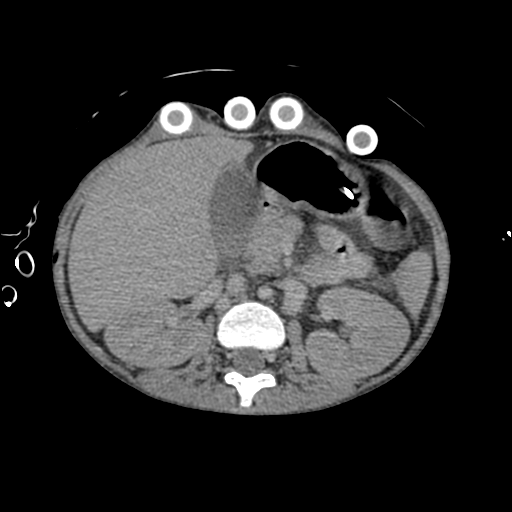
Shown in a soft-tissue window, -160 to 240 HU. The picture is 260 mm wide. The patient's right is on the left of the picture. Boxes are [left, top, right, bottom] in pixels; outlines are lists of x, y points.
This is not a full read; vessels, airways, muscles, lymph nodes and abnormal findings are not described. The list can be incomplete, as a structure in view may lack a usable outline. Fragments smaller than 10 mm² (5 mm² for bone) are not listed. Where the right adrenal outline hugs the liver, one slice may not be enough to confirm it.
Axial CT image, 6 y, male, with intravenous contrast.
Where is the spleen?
Outline 420,249 429,254 431,258 432,271 429,288 423,304 417,312 412,314 402,299 394,283 393,276 402,262 412,252.
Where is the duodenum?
Outline 262,196 284,207 286,212 284,215 276,220 270,221 265,226 262,234 255,245 252,258 249,261 243,261 240,259 240,257 248,241 252,228 260,214 260,200.
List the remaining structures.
Vertebral canal: outline 242,348 254,348 259,352 263,360 263,365 258,372 252,374 242,374 235,368 232,355 234,351
Liver: outline 204,137 238,140 252,146 241,160 222,167 209,192 206,216 217,256 213,274 203,286 186,296 142,295 131,298 115,308 102,325 92,329 76,304 70,273 73,235 86,206 102,180 138,153 162,144
Gallbladder: outline 239,165 242,165 250,175 258,204 255,220 241,252 237,259 229,262 223,260 216,250 208,210 210,197 219,177 228,168
Stomach: outline 293,139 317,143 359,172 367,190 367,200 354,217 330,218 309,209 291,207 270,198 258,188 254,180 258,160 271,147
Pancreas: outline 292,215 297,215 299,217 303,223 303,228 295,241 286,243 282,247 280,256 281,272 278,274 249,274 247,266 254,259 256,248 268,227 272,223
Small bowel: outline 315,221 326,222 340,230 362,253 369,255 374,260 375,271 362,279 350,279 314,286 298,278 296,275 298,267 319,247
Large bowel: outline 373,173 381,175 387,181 409,219 412,240 408,247 403,250 389,251 376,247 368,238 360,223 359,216 365,209 369,198 368,177
Right kidney: outline 139,298 163,300 200,319 201,338 189,357 174,365 146,368 129,363 113,352 106,338 106,324 118,309
Left kidney: outline 331,288 350,288 374,294 393,305 407,320 409,333 405,345 379,371 356,379 336,379 323,375 311,364 306,352 309,334 326,330 339,335 345,327 341,320 325,320 319,313 318,298
Bone: outline 244,303 256,303 270,309 281,322 283,340 274,353 258,348 226,346 220,342 218,332 222,319 232,308; outline 232,371 235,371 246,378 252,377 260,373 270,374 273,377 275,384 272,386 260,388 252,396 249,405 242,405 242,398 236,387 225,380 226,374
Body surface (skin): outline 279,94 290,94 303,100 337,127 342,141 351,149 369,157 380,154 412,178 431,199 445,228 449,246 449,281 437,324 419,354 396,376 354,399 316,411 240,415 183,407 146,395 98,364 66,325 52,274 54,235 62,208 93,167 133,137 167,104 190,102 211,107 224,117 232,130 242,130 256,119 265,100